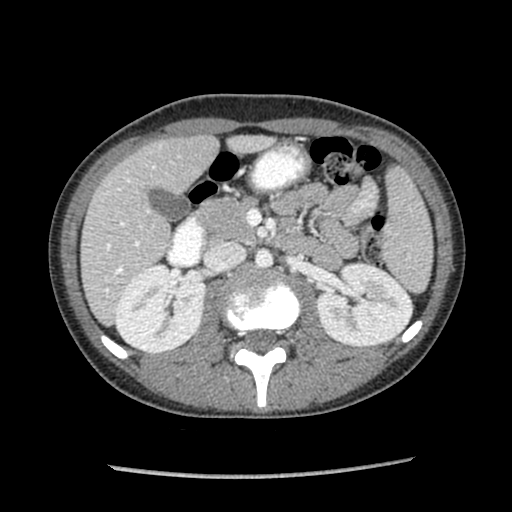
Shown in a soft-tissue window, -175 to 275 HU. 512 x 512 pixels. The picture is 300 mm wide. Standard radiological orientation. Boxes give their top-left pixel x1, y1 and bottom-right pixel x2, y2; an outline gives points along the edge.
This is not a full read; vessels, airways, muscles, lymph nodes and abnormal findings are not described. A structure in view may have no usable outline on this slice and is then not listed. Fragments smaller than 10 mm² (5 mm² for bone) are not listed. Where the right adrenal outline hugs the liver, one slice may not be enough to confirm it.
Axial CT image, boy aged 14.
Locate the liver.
Outline [193, 134, 215, 137, 219, 143, 218, 150, 208, 166, 184, 191, 157, 186, 146, 189, 149, 206, 167, 219, 167, 245, 160, 259, 138, 270, 127, 281, 117, 300, 112, 324, 102, 325, 86, 296, 80, 268, 82, 237, 90, 200, 117, 165, 149, 142]; x1=226 y1=135 x2=273 y2=153; area 45.3 cm².
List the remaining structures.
Right kidney: outline [157, 264, 179, 273, 190, 270, 198, 272, 204, 279, 205, 292, 201, 321, 195, 333, 172, 350, 150, 353, 129, 345, 121, 337, 116, 327, 116, 316, 120, 299, 130, 281, 143, 270]; area 21.4 cm²
Gallbladder: x1=146 y1=188 x2=190 y2=221; area 3.5 cm²
Duodenum: x1=165 y1=210 x2=207 y2=267; area 5.8 cm²
Large bowel: outline [223, 151, 229, 152, 239, 157, 243, 163, 242, 169, 233, 179, 227, 183, 222, 184, 220, 190, 214, 196, 194, 207, 192, 205, 191, 198, 187, 194, 189, 190, 202, 178, 218, 155]; outline [324, 135, 346, 137, 355, 146, 364, 143, 372, 144, 380, 149, 383, 155, 383, 163, 373, 171, 361, 173, 350, 184, 334, 185, 315, 163, 308, 150, 308, 146, 314, 137]; x1=360 y1=209 x2=384 y2=265; area 17.3 cm²
Pancreas: x1=199 y1=197 x2=258 y2=240; area 6.6 cm²
Vertebral canal: x1=244 y1=328 x2=278 y2=351
Stomach: x1=248 y1=140 x2=311 y2=192; area 7.9 cm²
Small bowel: outline [366, 176, 377, 183, 378, 201, 354, 229, 357, 253, 344, 259, 336, 270, 316, 264, 305, 254, 291, 253, 265, 243, 264, 240, 278, 229, 279, 218, 271, 203, 280, 195, 310, 182, 317, 182, 328, 190, 360, 186]; area 23.2 cm²
Left kidney: outline [350, 264, 366, 265, 383, 271, 409, 296, 412, 303, 409, 320, 393, 337, 371, 344, 350, 344, 331, 336, 324, 328, 317, 301, 325, 293, 350, 293, 351, 288, 340, 271]; area 18.9 cm²
Spleen: outline [393, 163, 401, 165, 409, 174, 431, 225, 432, 268, 421, 293, 407, 288, 387, 268, 380, 249, 380, 234, 388, 221, 386, 172]; area 16.8 cm²
Bone: x1=101 y1=336 x2=127 y2=358; outline [280, 283, 287, 286, 298, 301, 299, 310, 294, 321, 283, 329, 254, 328, 245, 330, 245, 333, 241, 335, 239, 333, 241, 331, 233, 325, 228, 318, 228, 310, 231, 310, 241, 321, 244, 320, 242, 316, 244, 312, 242, 310, 236, 311, 242, 306, 236, 304, 235, 297, 245, 294, 243, 296, 243, 306, 247, 306, 251, 309, 255, 308, 265, 300, 264, 298, 268, 288, 277, 286]; outline [276, 347, 282, 348, 285, 352, 286, 357, 284, 361, 277, 362, 272, 366, 266, 387, 266, 403, 264, 406, 260, 407, 257, 404, 256, 381, 252, 371, 247, 366, 238, 364, 234, 356, 239, 350, 245, 349, 262, 357]; x1=402 y1=321 x2=421 y2=341
Body surface (skin): outline [214, 93, 296, 94, 358, 108, 407, 131, 428, 150, 443, 171, 457, 202, 463, 226, 465, 262, 461, 285, 449, 317, 431, 348, 411, 371, 383, 391, 353, 405, 306, 417, 188, 417, 156, 409, 114, 388, 92, 367, 73, 340, 56, 303, 48, 264, 50, 225, 65, 184, 95, 147, 126, 124, 170, 102]